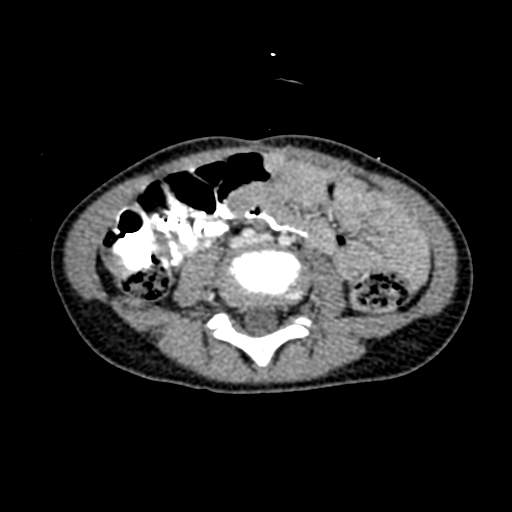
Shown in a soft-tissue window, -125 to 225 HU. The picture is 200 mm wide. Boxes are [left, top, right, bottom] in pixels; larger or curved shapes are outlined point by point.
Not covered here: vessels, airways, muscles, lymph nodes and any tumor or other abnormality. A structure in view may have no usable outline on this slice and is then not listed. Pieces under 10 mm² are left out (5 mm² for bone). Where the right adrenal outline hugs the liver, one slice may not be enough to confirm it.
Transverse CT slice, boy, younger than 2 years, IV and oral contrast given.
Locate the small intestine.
Outline 240,149 277,152 335,166 403,207 416,219 429,246 430,265 422,289 414,297 403,278 390,270 375,271 345,281 331,259 298,234 256,229 248,223 232,225 221,237 201,242 174,269 167,239 139,206 136,196 150,181 172,170 196,166.
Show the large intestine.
Outline 129,204 136,206 155,226 170,250 173,280 167,295 158,301 141,301 120,291 98,249 98,242 113,216; [348, 272, 411, 313].
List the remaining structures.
Bones: outline 221,313 227,316 231,326 238,333 251,338 260,338 272,334 294,324 295,321 301,317 307,319 310,323 309,325 302,325 308,332 306,335 290,338 281,343 273,351 268,362 262,366 242,348 229,341 220,339 213,334 215,331 207,324 215,315; [230, 250, 299, 294]
Skin surface: outline 284,134 318,136 361,150 419,182 449,210 463,232 472,263 469,303 449,342 427,363 398,377 268,394 227,394 164,383 124,371 100,357 72,324 52,276 52,247 67,215 109,178 168,146 204,137 251,141